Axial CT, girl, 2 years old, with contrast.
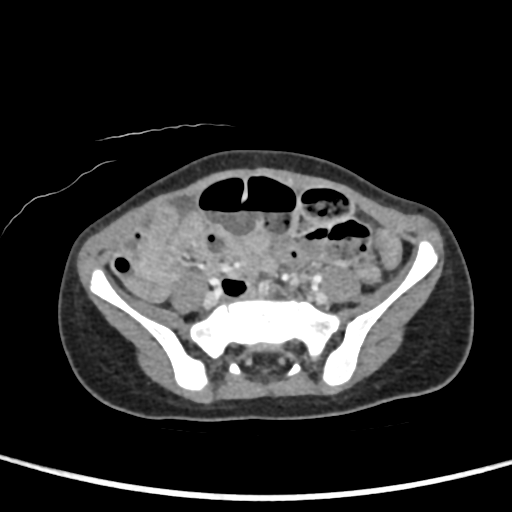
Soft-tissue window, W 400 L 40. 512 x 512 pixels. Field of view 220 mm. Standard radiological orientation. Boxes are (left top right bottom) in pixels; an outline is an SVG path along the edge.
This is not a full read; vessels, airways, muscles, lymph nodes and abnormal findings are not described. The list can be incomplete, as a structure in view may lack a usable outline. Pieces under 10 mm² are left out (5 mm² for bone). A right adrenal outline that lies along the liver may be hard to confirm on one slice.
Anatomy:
Small intestine at outline M164 203L170 204L181 215L194 211L208 225L218 226L235 238L253 232L277 239L289 237L307 263L295 271L276 275L262 272L255 291L248 299L229 301L222 299V287L214 272L194 255L184 253L178 260L175 282L169 295L160 302L145 301L114 273L111 259L118 247Z with a hole M220 259L240 260L242 265L230 274H222L217 266Z; about 18.9 cm² on this slice. Large intestine at (173 199 183 213); outline M238 175H263L297 189L326 186L345 193L353 202L354 215L359 221L374 229L386 228L397 235L401 242L399 263L390 270L385 268L375 246V266L382 279L375 285L367 284L359 281L346 267L307 256L289 235L276 236L254 230L236 236L221 225L209 223L197 209L199 193L217 180Z; (300 267 314 285); about 21.9 cm² on this slice. Skeleton at outline M95 270H100L103 273L112 289L124 302L142 316L169 329L178 340L184 352L203 365L207 381L202 388L192 390L182 387L175 378L170 358L158 340L126 311L91 290V279Z; outline M254 300L307 302L317 310L335 316L339 323L316 355L310 353L303 340L293 337L280 343L259 341L248 344L230 341L217 357H212L192 338L191 328L207 319L219 306Z; outline M423 241L431 245L437 257L436 262L420 279L401 293L372 324L359 348L355 367L349 378L340 384L330 385L323 378L324 368L331 353L343 342L348 324L359 315L379 305L399 287L412 268L418 254L419 245Z. The outer skin contour is at outline M237 149L288 151L321 158L389 192L422 204L441 217L454 235L465 260L474 303L471 346L462 367L449 382L429 393L345 415L307 420L230 422L137 417L104 404L82 385L66 357L58 324L62 275L75 241L101 216L166 174L209 154Z.